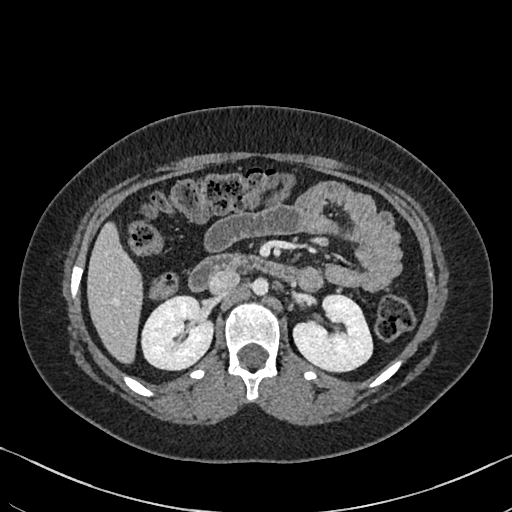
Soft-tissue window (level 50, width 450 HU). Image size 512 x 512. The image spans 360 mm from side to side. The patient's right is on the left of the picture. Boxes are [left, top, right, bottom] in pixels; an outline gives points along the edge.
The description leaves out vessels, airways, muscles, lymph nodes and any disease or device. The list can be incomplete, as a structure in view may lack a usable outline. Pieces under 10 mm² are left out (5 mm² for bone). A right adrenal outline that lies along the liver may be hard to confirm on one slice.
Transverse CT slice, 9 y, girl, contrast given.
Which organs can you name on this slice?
Liver, large bowel, right kidney, duodenum, small bowel, pancreas, vertebral canal and left kidney.
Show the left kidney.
Outline 328,295 342,295 352,300 361,310 371,336 371,355 364,363 348,371 331,371 315,365 300,352 294,341 293,328 301,322 318,324 328,332 347,332 342,322 333,322 326,316 323,301; area 19.7 cm².
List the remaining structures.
Liver: outline 110,221 116,226 119,242 138,267 143,282 135,356 131,363 120,361 108,350 92,321 88,305 90,256 100,232; area 27.4 cm²
Large bowel: outline 254,166 292,173 297,181 292,186 279,184 275,189 268,190 256,209 231,211 226,215 214,214 204,224 193,223 180,212 169,214 159,211 151,224 162,237 162,251 154,256 140,257 129,248 128,224 145,217 138,211 148,201 152,191 166,192 179,179 210,171 234,174; [149, 271, 178, 300]; [374, 294, 416, 342]; area 41.9 cm²
Right kidney: outline 177,296 190,296 198,302 197,319 211,321 212,336 209,347 196,362 183,369 166,370 154,366 145,358 141,333 149,315 163,302; area 20.1 cm²
Duodenum: outline 229,253 233,254 233,259 231,262 225,269 216,271 211,276 208,285 204,289 199,291 192,291 190,289 188,284 188,278 195,267 204,258; outline 242,254 256,256 277,264 293,267 297,269 298,275 294,281 286,282 262,271 253,271 247,274 242,274 236,271 236,268 241,262; area 9.3 cm²
Small bowel: outline 325,181 342,182 370,196 378,210 392,214 393,226 401,235 402,271 382,291 347,287 326,278 325,266 329,263 366,271 355,255 359,243 333,235 300,232 252,236 241,238 220,251 209,252 204,248 204,237 218,220 257,213 263,209 268,194 285,188 291,194 280,203 291,205 303,192 with a hole 329,197 345,203 356,223 351,235 342,233 336,223 323,216 322,206; [299, 266, 323, 292]; area 49.2 cm²
Pancreas: [228, 252, 241, 270]
Vertebral canal: [237, 343, 267, 367]
Bone: [71, 266, 82, 295]; outline 125,377 129,377 135,380 149,390 151,394 142,395 135,392 128,386 124,379; [190, 369, 204, 378]; outline 244,304 255,304 268,310 275,317 279,329 275,357 276,373 271,377 266,376 260,380 257,385 257,396 253,399 248,399 247,388 243,379 228,370 230,353 226,342 226,321 235,308 with a hole 251,341 259,343 269,353 265,367 254,374 241,368 236,356 236,352; [304, 371, 316, 379]; outline 396,362 400,363 398,368 387,379 377,385 370,385 377,377
Body surface (skin): outline 248,105 282,106 331,114 394,141 433,171 455,195 473,221 487,253 493,304 489,328 477,356 462,376 421,415 396,433 362,449 296,463 206,463 149,453 106,433 66,406 45,383 24,343 18,312 22,265 42,214 60,190 108,147 152,122 194,110